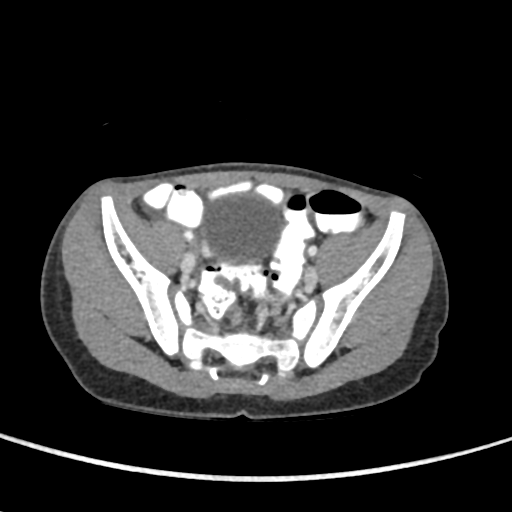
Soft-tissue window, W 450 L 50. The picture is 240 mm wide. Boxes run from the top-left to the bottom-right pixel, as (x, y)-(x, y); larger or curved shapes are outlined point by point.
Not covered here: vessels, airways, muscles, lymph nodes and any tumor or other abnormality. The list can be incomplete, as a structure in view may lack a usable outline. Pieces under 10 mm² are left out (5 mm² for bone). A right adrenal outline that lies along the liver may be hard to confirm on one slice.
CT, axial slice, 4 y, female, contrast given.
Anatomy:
Large intestine: (141, 182)-(203, 228); outline (321, 187) (342, 190) (362, 202) (364, 214) (358, 228) (353, 233) (337, 235) (315, 233) (314, 240) (305, 248) (307, 261) (301, 278) (285, 303) (278, 305) (241, 297) (220, 319) (214, 319) (196, 288) (203, 265) (220, 262) (261, 263) (266, 266) (284, 226) (282, 204) (285, 198) (292, 192) (308, 193); about 23.2 cm² on this slice
Small intestine: (201, 238)-(215, 260); outline (242, 180) (275, 185) (284, 191) (283, 198) (280, 203) (276, 204) (259, 193) (246, 190) (235, 190) (225, 192) (216, 196) (211, 201) (206, 196) (206, 193) (215, 186); about 2.6 cm² on this slice
Urinary bladder: outline (238, 192) (265, 198) (276, 207) (281, 216) (281, 229) (275, 244) (265, 257) (256, 262) (226, 261) (217, 255) (207, 238) (206, 217) (211, 204) (222, 195); about 9.7 cm² on this slice
Rectum: (227, 304)-(242, 325)
Skeleton: outline (104, 196) (111, 197) (116, 215) (136, 249) (150, 265) (169, 280) (166, 293) (177, 323) (178, 350) (175, 353) (170, 355) (166, 353) (154, 337) (133, 288) (109, 252) (102, 220) (101, 199); (175, 291)-(191, 325); outline (188, 328) (221, 338) (228, 335) (247, 334) (271, 341) (292, 339) (297, 344) (299, 353) (297, 361) (289, 370) (284, 371) (279, 368) (278, 358) (269, 354) (262, 355) (250, 363) (238, 366) (219, 351) (205, 347) (201, 351) (199, 359) (201, 367) (195, 369) (190, 365) (192, 360) (183, 351) (184, 335); (292, 300)-(315, 339); outline (393, 211) (404, 214) (400, 244) (393, 261) (356, 308) (334, 348) (316, 366) (308, 365) (304, 359) (304, 350) (324, 310) (323, 293) (344, 282) (366, 261) (381, 241)
Outer skin contour: outline (219, 162) (300, 167) (344, 182) (391, 192) (410, 202) (420, 212) (439, 247) (449, 299) (435, 356) (411, 388) (393, 399) (360, 409) (280, 421) (253, 421) (190, 419) (123, 409) (97, 400) (78, 383) (47, 333) (40, 306) (44, 259) (63, 216) (84, 190) (101, 180)